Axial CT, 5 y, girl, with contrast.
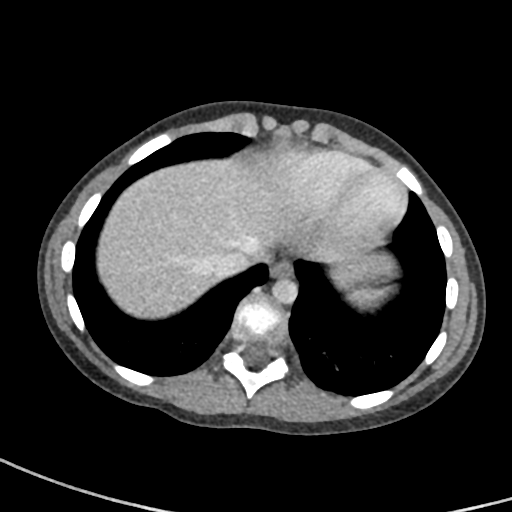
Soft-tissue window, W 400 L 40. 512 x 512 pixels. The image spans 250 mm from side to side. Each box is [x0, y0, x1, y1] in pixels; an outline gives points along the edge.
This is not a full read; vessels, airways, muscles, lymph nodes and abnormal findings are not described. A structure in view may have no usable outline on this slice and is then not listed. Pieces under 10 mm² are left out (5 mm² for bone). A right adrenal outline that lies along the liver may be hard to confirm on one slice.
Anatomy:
Spinal canal: outline 254,341 264,343 269,350 268,359 266,362 260,365 254,365 250,363 245,357 245,349 247,345. The right lung is at outline 207,132 238,134 246,141 223,155 162,165 128,183 111,202 95,234 91,252 95,281 112,306 124,316 136,322 171,326 187,320 220,290 250,276 256,267 265,267 267,276 237,302 227,330 198,365 182,373 153,375 115,361 92,336 74,294 76,247 100,201 127,170 179,138. Left lung at outline 411,194 417,197 433,225 445,265 445,302 437,334 421,360 393,385 358,395 325,389 304,370 300,352 290,334 292,309 300,293 296,265 302,263 313,269 359,323 374,330 387,328 404,306 404,291 409,285 408,272 393,244 395,232 408,213 with a hole 323,349 338,365 340,374 321,354. Heart: outline 280,147 338,150 378,164 392,173 405,190 403,215 387,233 357,248 330,249 299,239 278,215 256,170 256,159 261,152. Esophagus at [273, 261, 292, 277]. Liver: outline 252,156 255,157 255,175 267,200 284,227 297,240 324,250 385,252 395,262 396,275 385,281 344,290 334,282 329,263 297,255 277,242 261,259 219,279 171,313 141,317 123,309 107,289 98,261 104,227 122,195 141,179 161,170 206,161 240,162. Spleen at outline 393,284 395,285 391,291 379,303 369,308 358,307 348,300 346,297 348,293 354,290 363,288 381,289. Skeleton: [62, 242, 74, 270]; [68, 298, 83, 327]; [79, 195, 99, 224]; [117, 367, 150, 385]; outline 161,135 165,135 168,138 169,140 166,144 154,150 138,161 130,161 132,155 139,148; outline 232,352 240,357 244,367 250,372 259,373 278,359 281,359 285,363 286,370 281,377 269,381 260,386 250,396 247,394 244,386 239,379 224,365 225,356; outline 248,305 259,305 268,308 273,312 277,318 263,332 255,332 239,317 241,311; outline 377,392 388,392 390,395 386,400 370,407 356,407 352,403 352,401 357,397; [398, 168, 420, 192]; [426, 334, 445, 362]; [438, 227, 451, 254]; [446, 279, 457, 307]. Outer skin contour: outline 235,100 324,109 373,126 420,164 457,213 481,266 485,320 481,340 466,370 427,407 386,425 343,433 297,435 260,429 204,427 131,403 104,390 86,377 56,342 40,305 37,265 44,233 62,200 101,159 149,126 195,106.